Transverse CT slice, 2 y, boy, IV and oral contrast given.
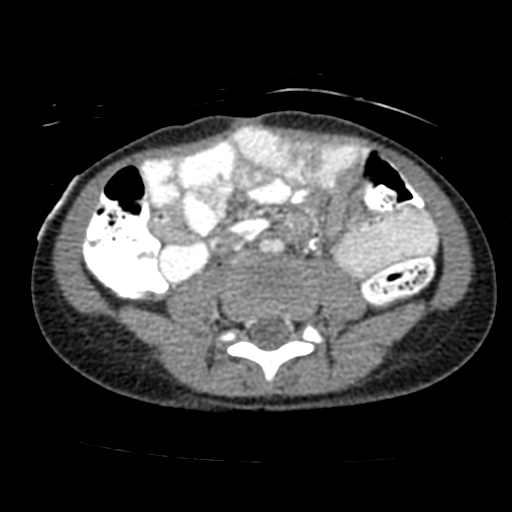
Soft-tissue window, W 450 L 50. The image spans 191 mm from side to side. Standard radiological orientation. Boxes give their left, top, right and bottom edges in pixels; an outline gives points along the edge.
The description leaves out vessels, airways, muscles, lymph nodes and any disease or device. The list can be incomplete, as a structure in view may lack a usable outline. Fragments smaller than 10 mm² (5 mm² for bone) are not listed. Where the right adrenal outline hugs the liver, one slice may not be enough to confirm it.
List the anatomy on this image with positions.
- Large intestine: outline (127, 162) (135, 163) (143, 176) (149, 210) (147, 226) (161, 244) (157, 268) (168, 290) (156, 299) (124, 299) (115, 295) (94, 275) (82, 254) (88, 221) (99, 202) (102, 183) (112, 170); outline (301, 206) (310, 206) (313, 208) (321, 222) (323, 246) (321, 253) (317, 257) (309, 256) (300, 252) (283, 240) (273, 229) (273, 225) (283, 213); outline (365, 145) (379, 149) (401, 170) (423, 199) (423, 206) (404, 205) (391, 213) (385, 214) (373, 212) (366, 207) (359, 170) (360, 149); outline (420, 256) (432, 257) (435, 266) (432, 280) (420, 291) (396, 305) (380, 311) (372, 309) (364, 298) (359, 284) (387, 266); about 21.2 cm² on this slice
- Small intestine: outline (252, 124) (294, 140) (359, 144) (357, 170) (364, 208) (382, 216) (405, 207) (426, 209) (439, 233) (436, 252) (404, 257) (360, 279) (353, 279) (325, 253) (326, 237) (320, 213) (310, 204) (300, 204) (284, 210) (269, 227) (243, 246) (214, 259) (181, 283) (171, 284) (158, 267) (163, 244) (149, 226) (149, 195) (138, 161) (152, 156) (195, 152) (215, 144) (241, 126); about 37.0 cm² on this slice
- Skeleton: left=223, top=333, right=233, bottom=339; outline (308, 326) (317, 332) (321, 340) (318, 342) (309, 342) (313, 346) (313, 349) (309, 353) (294, 356) (281, 363) (272, 378) (269, 380) (266, 378) (262, 367) (257, 362) (246, 357) (231, 355) (227, 351) (231, 345) (240, 341) (249, 342) (264, 351) (276, 350) (291, 341) (306, 342) (307, 340) (304, 339) (303, 333)
- Outer skin contour: outline (276, 110) (330, 114) (368, 127) (422, 158) (458, 191) (485, 234) (496, 277) (493, 319) (477, 350) (454, 372) (414, 393) (373, 403) (290, 413) (218, 413) (153, 405) (114, 393) (74, 370) (44, 337) (36, 319) (31, 292) (38, 235) (66, 187) (89, 167) (154, 130) (210, 115) (252, 115)